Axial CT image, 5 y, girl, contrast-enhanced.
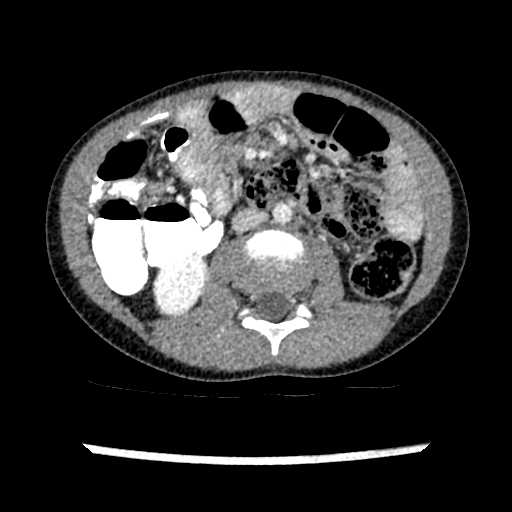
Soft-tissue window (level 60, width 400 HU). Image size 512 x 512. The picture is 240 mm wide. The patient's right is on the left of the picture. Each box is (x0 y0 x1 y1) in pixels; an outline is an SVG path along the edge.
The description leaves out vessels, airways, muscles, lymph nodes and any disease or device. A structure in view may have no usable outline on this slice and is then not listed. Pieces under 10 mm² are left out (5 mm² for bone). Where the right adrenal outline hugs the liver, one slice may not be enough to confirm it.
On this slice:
Large intestine at outline M112 197L136 202H178L188 209L201 229V240L195 250L165 265L155 266L143 286L131 295H122L108 287L92 246L88 223L90 209L101 200Z; outline M304 91L334 96L355 104L376 117L389 132L388 170L380 179L384 224L390 234L413 244L417 255L409 285L394 297L371 301L360 297L350 286L348 268L368 247L367 242L352 234L341 240L330 239L311 218L296 208L292 199H282L269 209H259L248 205L243 198L245 177L283 158L299 160L307 174L315 179L338 180L354 171L356 159L344 147L329 135L309 130L294 117L293 102Z. Small intestine: outline M254 83L300 90L290 105L294 119L307 131L338 144L352 157L351 165L343 168L334 166L313 151L283 121L277 117L265 119L260 127L278 142L279 150L256 145L246 147L247 159L268 162L258 168L240 171L239 201L225 220L221 241L207 256L195 252L202 242L203 230L180 192L172 199L151 201L113 195L89 205L92 179L102 155L135 125L191 100Z; outline M393 139L400 142L406 149L423 196L424 227L421 237L416 242L391 233L386 225L383 179L390 170L387 155Z. The right kidney is at (153 257 207 315). The spinal canal is at (256 291 289 321). Bones: outline M300 306H304L309 312V316L307 318V325L305 327L295 329L287 334L279 342L277 351L275 353H273L272 351V347L269 340L263 334L255 329H251L243 325V320L246 317H251L257 320H264L271 323H280L291 320L296 316L298 308Z; (246 230 302 261). Skin surface: outline M232 70L308 72L372 92L424 126L445 150L457 171L467 204L469 238L455 288L439 315L421 334L367 368L334 377L272 376L232 382L195 381L171 375L128 356L100 337L72 308L54 277L46 246V208L54 176L76 141L112 112L155 90L195 76Z.